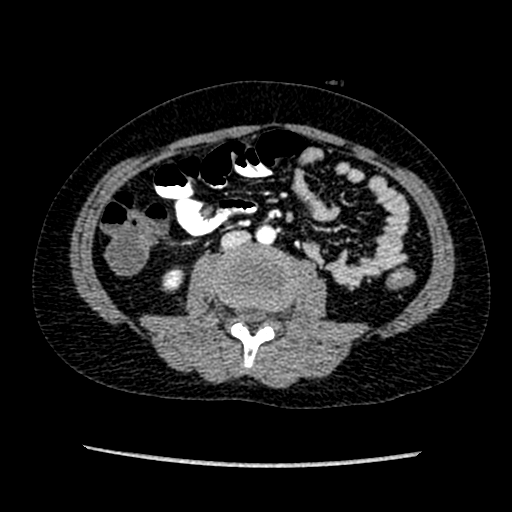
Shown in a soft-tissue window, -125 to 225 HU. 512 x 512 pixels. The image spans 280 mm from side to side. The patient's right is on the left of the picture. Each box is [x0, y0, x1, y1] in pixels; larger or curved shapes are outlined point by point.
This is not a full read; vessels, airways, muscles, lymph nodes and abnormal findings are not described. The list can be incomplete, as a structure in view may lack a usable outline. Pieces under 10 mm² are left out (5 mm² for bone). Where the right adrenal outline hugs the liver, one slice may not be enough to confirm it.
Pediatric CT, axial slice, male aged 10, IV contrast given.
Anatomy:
[{"structure": "small bowel", "location": ["outline 277,128 296,132 310,145 323,150 325,156 322,161 305,166 304,179 320,200 338,208 336,216 327,221 312,217 308,206 292,188 296,162 284,159 274,167 274,173 266,177 248,177 232,171 222,186 195,179 191,194 203,201 203,209 207,213 230,198 251,200 259,207 255,212 228,217 210,233 200,236 188,233 176,218 175,202 161,196 154,188 156,167 188,156 201,157 225,140 251,144 260,132", "outline 375,175 384,177 387,186 398,190 409,204 409,221 402,243 407,259 379,274 364,277 358,288 349,290 335,281 328,271 306,254 302,242 306,239 315,242 322,258 327,262 333,261 343,250 347,251 346,263 349,265 370,257 375,251 375,242 384,228 387,215 368,186 369,179", "outline 339,161 343,161 351,167 361,170 365,174 365,176 359,181 353,182 345,175 337,173 334,168"]},
{"structure": "large bowel", "location": ["outline 123,191 133,196 139,209 158,202 168,209 170,216 169,228 150,248 147,263 140,271 129,276 119,275 111,269 104,257 111,239 99,229 100,218 108,201 116,193", "[385, 266, 416, 291]"]},
{"structure": "right kidney", "location": ["[163, 268, 182, 290]"]},
{"structure": "bone", "location": ["outline 236,323 240,323 251,336 254,336 266,326 269,326 274,333 274,336 271,339 262,342 257,347 252,363 249,367 247,367 244,364 245,352 243,342 233,335 231,332 231,327"]},
{"structure": "body surface (skin)", "location": ["outline 243,80 291,82 328,88 373,106 412,132 453,177 479,226 490,280 489,314 483,336 471,358 454,376 431,389 385,403 325,409 281,409 245,401 163,399 111,389 75,371 51,348 34,311 32,269 44,218 62,184 99,143 146,110 193,90"]}]